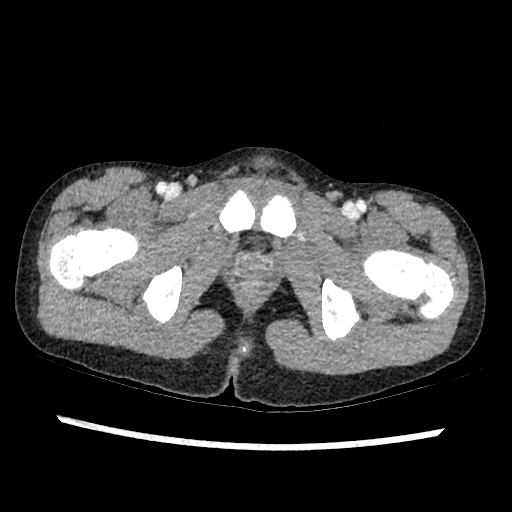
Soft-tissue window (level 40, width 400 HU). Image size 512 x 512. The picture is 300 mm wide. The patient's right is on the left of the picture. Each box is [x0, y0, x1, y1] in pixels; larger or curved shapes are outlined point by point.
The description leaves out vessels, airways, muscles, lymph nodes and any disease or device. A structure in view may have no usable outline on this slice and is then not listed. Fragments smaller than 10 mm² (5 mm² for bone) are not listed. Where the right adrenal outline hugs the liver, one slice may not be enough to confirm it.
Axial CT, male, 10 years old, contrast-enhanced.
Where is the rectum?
Outline 246,275 256,276 260,278 264,283 264,288 261,294 251,302 246,301 240,295 237,288 239,280.
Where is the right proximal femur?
Outline 112,229 126,232 134,238 136,249 133,254 92,275 84,272 82,274 83,280 77,287 64,286 51,270 53,247 61,240 69,236 75,237 81,232.
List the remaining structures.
- Urinary bladder: [249, 235, 265, 248]
- Prostate: outline 246,254 260,254 264,256 267,259 269,265 267,272 263,275 254,273 241,273 238,269 238,262 239,259
- Left proximal femur: outline 388,250 413,256 446,273 451,284 452,297 438,315 429,318 421,312 420,309 424,304 433,301 424,289 417,297 409,298 384,289 371,278 366,270 367,260 376,253
- Other bones: outline 174,266 178,266 182,274 182,284 178,306 168,320 161,322 150,313 143,295 155,276 166,272; outline 239,190 242,191 249,200 254,209 255,217 253,223 249,228 231,232 222,225 219,220 219,216 230,198; outline 276,195 284,197 290,203 290,207 293,210 295,218 296,226 294,230 285,237 276,235 270,231 266,231 262,228 260,224 260,218 263,209; outline 327,279 331,280 334,285 350,294 359,317 359,319 345,335 334,340 328,337 321,321 321,290
- Skin surface: outline 248,147 291,152 326,174 348,182 398,184 422,190 454,208 469,227 483,266 485,309 481,329 471,348 443,369 382,393 333,405 272,407 249,403 229,393 203,398 169,393 91,371 48,355 32,344 16,314 14,293 18,257 30,214 43,193 57,179 76,168 100,162 134,160 187,166